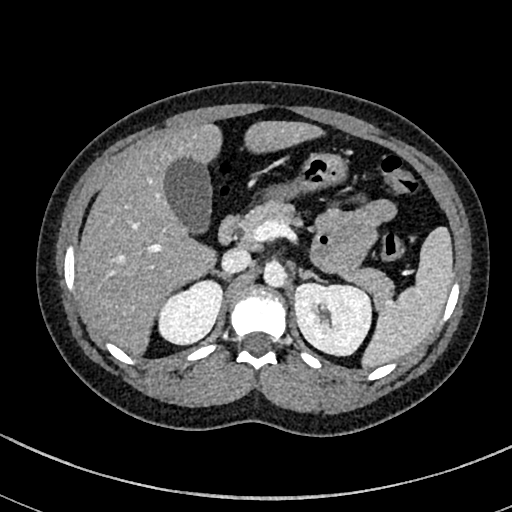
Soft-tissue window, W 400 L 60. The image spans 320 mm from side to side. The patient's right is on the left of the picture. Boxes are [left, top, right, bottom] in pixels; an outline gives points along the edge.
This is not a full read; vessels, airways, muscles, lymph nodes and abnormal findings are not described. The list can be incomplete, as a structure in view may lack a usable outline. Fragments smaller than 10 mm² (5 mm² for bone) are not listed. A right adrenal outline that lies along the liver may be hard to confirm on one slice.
Pediatric CT, axial slice, 10-year-old female, contrast given.
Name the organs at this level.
Liver, right kidney, gallbladder, right adrenal gland, large intestine, duodenum, pancreas, spinal canal, stomach, left kidney, left adrenal gland, small intestine and spleen.
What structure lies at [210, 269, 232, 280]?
Right adrenal gland.
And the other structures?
Liver: outline 204,124 215,124 221,132 221,145 214,157 206,163 192,153 174,154 164,162 158,185 165,208 179,229 213,249 217,257 207,272 172,290 163,299 153,319 145,351 136,357 100,335 80,304 76,266 84,224 97,196 130,155 165,134; outline 278,120 314,124 322,128 325,133 314,139 274,151 261,154 249,152 244,145 243,140 247,128 258,121
Right kidney: outline 207,279 216,281 222,288 221,304 212,328 200,340 188,345 177,345 166,340 158,329 158,317 164,303 172,295 198,281
Gallbladder: outline 182,155 198,158 207,169 211,181 211,216 207,229 201,234 189,233 179,225 168,208 162,193 161,181 166,164 170,159
Large intestine: outline 221,161 229,162 233,167 228,177 228,183 231,185 232,188 230,193 225,197 220,197 216,193 216,188 220,180 216,171 216,166; outline 391,152 397,154 402,159 402,168 405,170 409,170 421,183 420,188 414,193 396,193 391,190 382,180 378,169 378,162 381,156; outline 386,232 393,232 398,235 405,242 407,250 401,258 383,262 380,259 379,241 382,235
Duodenum: outline 229,213 241,214 242,216 232,231 231,242 229,245 224,246 218,242 217,230 222,219
Pancreas: outline 268,201 276,201 294,205 295,215 292,222 290,224 286,224 277,219 265,219 258,224 253,234 255,241 264,246 263,251 252,251 240,247 234,240 234,230 251,209; outline 362,268 375,268 386,274 394,284 395,289 392,299 387,305 381,309 375,309 373,296 367,290 360,285 344,279 340,276 340,274
Spinal canal: outline 252,331 265,332 271,338 271,347 265,354 255,356 245,349 243,343 244,337 246,334
Stomach: outline 315,153 332,153 342,157 348,168 347,180 340,185 301,195 288,201 260,199 260,195 265,187 295,177 305,160
Left kidney: outline 302,283 318,283 325,286 351,285 367,294 371,303 371,323 364,339 351,354 331,355 316,348 305,338 298,326 294,305 295,288
Left adrenal gland: [298, 267, 327, 282]
Small intestine: outline 360,191 365,192 370,201 387,198 396,206 397,213 389,222 376,228 378,237 359,267 338,273 324,273 313,265 308,256 315,231 315,218 326,209 330,198 350,196
Spleen: outline 438,226 446,227 450,234 452,275 434,325 404,355 382,365 363,367 360,358 378,316 393,304 403,290 415,283 422,242
Skeleton: outline 70,247 73,252 74,262 74,276 71,288 68,287 64,274 64,262 66,253; [107, 344, 132, 363]; [188, 345, 215, 360]; outline 250,288 263,292 273,292 279,296 281,306 284,310 285,326 276,340 274,340 275,338 271,334 260,330 251,331 239,336 232,325 232,313 234,308 236,304 244,298 244,293; outline 243,351 246,351 255,358 259,358 268,352 272,352 275,356 276,362 274,364 268,362 256,368 249,362 237,361 239,354; [301, 353, 320, 368]; [368, 364, 395, 379]; outline 455,284 458,287 457,300 449,317 444,319 443,318 447,300
Outer skin contour: outline 250,80 326,88 375,102 396,112 420,128 452,158 471,183 483,210 489,242 489,280 483,316 467,353 454,371 424,399 399,415 361,431 314,437 258,423 201,431 148,423 110,404 71,369 57,349 42,315 36,287 38,237 52,192 71,162 105,129 143,106 204,86